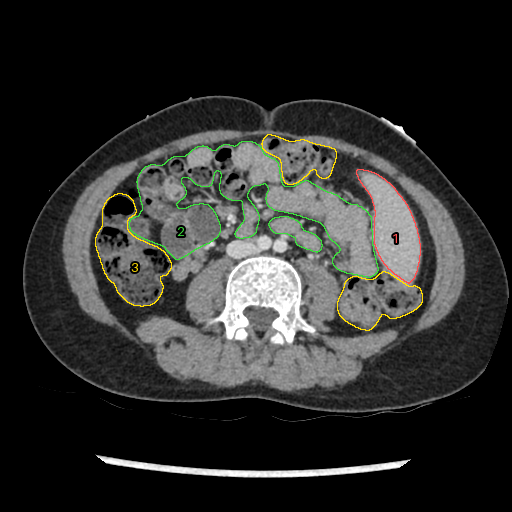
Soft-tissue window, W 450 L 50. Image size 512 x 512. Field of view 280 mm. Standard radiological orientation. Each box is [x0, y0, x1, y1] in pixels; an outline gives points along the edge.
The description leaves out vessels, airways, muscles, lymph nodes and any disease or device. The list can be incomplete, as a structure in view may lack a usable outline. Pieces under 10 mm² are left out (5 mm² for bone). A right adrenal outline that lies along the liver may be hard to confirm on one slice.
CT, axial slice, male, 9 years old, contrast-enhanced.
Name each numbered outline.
1: spleen
2: small bowel
3: large bowel
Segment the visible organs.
| Label | Position |
|---|---|
| Spleen | outline 357,169 368,170 384,178 395,188 411,212 419,237 420,255 417,271 409,283 388,269 378,255 374,244 374,206 370,195 358,179 |
| Small bowel | outline 241,141 255,142 266,155 278,162 280,178 285,186 308,180 365,209 371,216 377,272 367,277 337,269 332,258 340,249 324,227 317,221 269,207 265,199 268,188 264,183 253,186 247,194 259,215 256,232 249,237 236,237 234,233 244,219 242,202 228,199 220,193 221,174 217,170 209,186 197,185 183,177 181,182 186,194 176,204 185,208 203,203 213,209 220,232 212,241 175,259 163,246 130,230 130,219 142,209 136,181 145,166 161,165 173,156 184,156 197,146 215,150 223,144 234,146; outline 279,216 288,216 293,218 301,224 304,230 315,234 321,240 321,249 317,252 306,249 297,245 294,237 286,233 273,232 270,229 268,223 272,218 |
| Large bowel | outline 117,193 128,195 136,209 135,214 127,221 128,230 137,238 163,250 171,262 168,273 160,277 162,292 150,305 133,305 117,292 104,273 96,250 95,237 102,225 102,208 106,200; [261, 134, 336, 184]; outline 382,271 390,273 409,286 419,287 422,293 421,304 400,317 389,318 382,314 369,330 360,329 345,321 337,310 337,301 345,281 352,276 372,279 |
| Bone | outline 258,257 276,258 290,265 295,271 301,291 299,315 312,328 311,331 297,327 291,341 276,343 272,339 277,331 272,324 278,317 278,312 273,307 250,304 242,311 247,319 245,337 238,339 226,335 226,326 218,318 226,304 228,279 240,263 |
| Body surface (skin) | outline 203,96 239,97 268,107 306,99 341,102 394,123 413,139 481,219 510,280 510,297 497,338 484,368 471,383 433,403 382,413 328,413 254,398 152,401 116,395 95,387 70,371 48,350 30,319 23,287 26,247 43,206 68,175 113,136 163,108 |